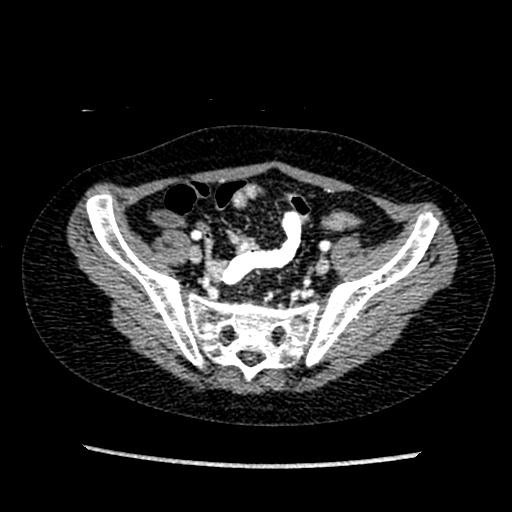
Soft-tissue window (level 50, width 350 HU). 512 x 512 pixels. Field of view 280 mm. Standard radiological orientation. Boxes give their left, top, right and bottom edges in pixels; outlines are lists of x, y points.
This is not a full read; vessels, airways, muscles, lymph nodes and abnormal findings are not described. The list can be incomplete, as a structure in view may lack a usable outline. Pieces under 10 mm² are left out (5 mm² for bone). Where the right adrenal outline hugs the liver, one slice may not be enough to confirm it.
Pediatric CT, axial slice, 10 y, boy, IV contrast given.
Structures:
[{"structure": "small intestine", "location": ["left=162, top=180, right=211, bottom=217", "outline (293, 193) (301, 195) (311, 207) (311, 213) (303, 221) (299, 244) (293, 258) (279, 267) (254, 268) (235, 283) (212, 281) (205, 270) (204, 237) (195, 224) (196, 221) (201, 220) (208, 225) (211, 232) (211, 255) (215, 259) (229, 260) (235, 253) (226, 231) (228, 229) (252, 238) (263, 250) (271, 250) (282, 245) (287, 239) (281, 221) (291, 209) (288, 198)", "left=213, top=179, right=265, bottom=210"]},
{"structure": "large intestine", "location": ["left=149, top=210, right=187, bottom=227", "left=320, top=211, right=362, bottom=233"]},
{"structure": "skeleton", "location": ["outline (105, 194) (111, 198) (117, 228) (132, 253) (150, 269) (177, 281) (186, 324) (202, 355) (201, 366) (194, 364) (184, 354) (140, 281) (105, 251) (96, 237) (87, 212) (87, 203) (93, 196)", "outline (190, 294) (197, 294) (200, 296) (199, 300) (202, 304) (201, 306) (196, 308) (200, 311) (200, 317) (195, 326) (195, 328) (198, 331) (196, 333) (194, 332) (194, 326) (192, 325) (192, 322) (190, 320) (190, 311) (188, 309) (190, 307) (188, 303) (188, 298)", "left=199, top=323, right=223, bottom=341", "outline (247, 310) (257, 317) (259, 323) (273, 326) (269, 331) (269, 335) (264, 337) (274, 347) (278, 348) (285, 343) (291, 349) (300, 347) (302, 353) (299, 356) (290, 356) (286, 353) (288, 351) (286, 349) (282, 349) (278, 355) (277, 362) (284, 367) (264, 367) (249, 379) (237, 365) (222, 364) (216, 361) (214, 358) (219, 358) (223, 355) (220, 346) (227, 347) (239, 337) (235, 327) (242, 325) (243, 313) with a hole (239, 349) (263, 352) (266, 355) (266, 359) (253, 367) (248, 367) (236, 357) (235, 352)", "outline (294, 320) (299, 322) (303, 326) (302, 335) (300, 335) (298, 339) (303, 342) (307, 340) (306, 343) (303, 343) (301, 345) (293, 345) (291, 343) (292, 338) (284, 327) (285, 324) (288, 324)", "left=305, top=303, right=318, bottom=338", "outline (428, 212) (438, 223) (414, 268) (369, 297) (357, 312) (357, 317) (353, 317) (346, 324) (323, 355) (315, 363) (308, 365) (306, 355) (318, 335) (320, 321) (334, 289) (342, 283) (361, 279) (380, 269) (406, 243) (418, 218)"]},
{"structure": "outer skin contour", "location": ["outline (246, 124) (318, 129) (349, 136) (444, 185) (471, 210) (492, 253) (495, 267) (493, 294) (471, 345) (433, 385) (393, 407) (348, 421) (305, 427) (225, 425) (165, 413) (104, 391) (68, 370) (44, 345) (24, 302) (21, 261) (28, 233) (55, 193) (75, 175) (101, 162) (140, 152) (198, 129)"]}]